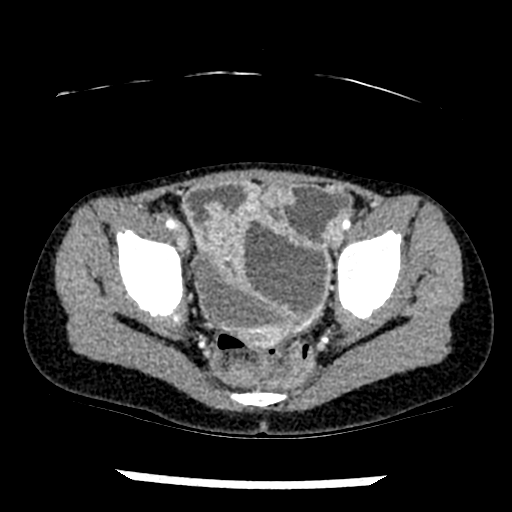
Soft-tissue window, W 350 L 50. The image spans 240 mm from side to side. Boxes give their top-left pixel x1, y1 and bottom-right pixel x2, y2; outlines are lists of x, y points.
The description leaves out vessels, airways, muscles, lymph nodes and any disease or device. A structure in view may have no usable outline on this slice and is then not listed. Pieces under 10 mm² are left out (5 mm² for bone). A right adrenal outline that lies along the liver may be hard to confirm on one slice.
Pediatric CT, axial slice, female, 5 years old, contrast-enhanced.
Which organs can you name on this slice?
Small intestine, urinary bladder, rectum and uterus and cervix.
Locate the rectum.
Outline [218, 332, 235, 335, 258, 349, 272, 347, 280, 351, 298, 339, 305, 339, 313, 350, 314, 369, 300, 385, 287, 389, 230, 385, 219, 379, 210, 366, 214, 338].
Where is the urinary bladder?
Outline [201, 250, 209, 252, 244, 291, 286, 312, 290, 317, 290, 322, 283, 326, 257, 328, 234, 328, 214, 322, 202, 302, 194, 271, 194, 259].
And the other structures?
Small intestine: outline [223, 181, 312, 184, 350, 196, 351, 208, 334, 222, 327, 238, 329, 278, 325, 300, 315, 312, 296, 317, 251, 293, 233, 278, 211, 251, 197, 247, 181, 209, 182, 195, 194, 186]
Uterus and cervix: x1=236 y1=328 x2=287 y2=347
Bones: outline [126, 230, 130, 230, 142, 239, 167, 244, 176, 251, 180, 260, 182, 295, 171, 313, 153, 316, 147, 310, 140, 308, 128, 293, 120, 273, 117, 242, 118, 233]; x1=231 y1=393 x2=285 y2=406; outline [389, 230, 400, 235, 397, 279, 389, 297, 369, 316, 359, 318, 343, 307, 339, 299, 339, 258, 349, 245, 380, 236]
Skin surface: outline [232, 162, 322, 166, 410, 186, 444, 207, 473, 244, 491, 292, 493, 340, 488, 357, 477, 375, 444, 399, 370, 427, 293, 439, 198, 433, 140, 411, 70, 393, 50, 382, 28, 353, 23, 316, 38, 258, 65, 213, 86, 195, 103, 188]